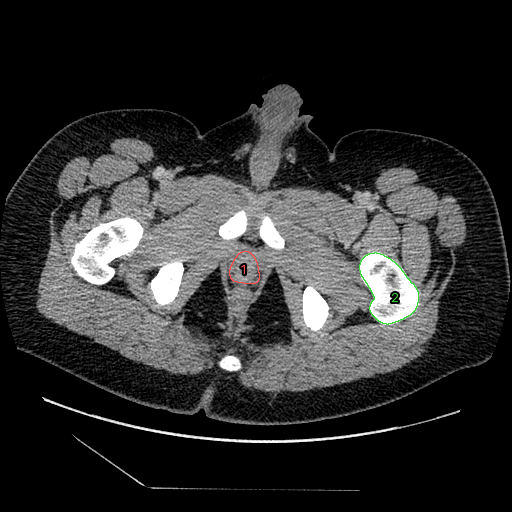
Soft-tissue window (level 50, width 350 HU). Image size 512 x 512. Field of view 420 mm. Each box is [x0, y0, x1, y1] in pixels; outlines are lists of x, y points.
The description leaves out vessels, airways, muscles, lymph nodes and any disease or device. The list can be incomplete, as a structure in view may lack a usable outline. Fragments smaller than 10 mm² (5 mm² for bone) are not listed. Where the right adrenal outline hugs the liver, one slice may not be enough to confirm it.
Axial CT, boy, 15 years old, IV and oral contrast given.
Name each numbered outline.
1: prostate
2: left proximal femur
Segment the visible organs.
[{"structure": "rectum", "location": ["outline 236,286 242,286 247,288 252,293 247,305 240,312 234,311 230,304 230,293 232,289"]},
{"structure": "prostate", "location": ["outline 242,251 250,252 257,262 259,279 255,283 237,282 233,281 230,278 230,266 237,254"]},
{"structure": "right proximal femur", "location": ["outline 120,218 132,218 142,225 143,232 137,246 130,252 110,261 114,274 108,281 104,283 88,281 72,265 71,259 76,245 96,226"]},
{"structure": "left proximal femur", "location": ["outline 374,252 383,254 394,261 418,291 418,302 415,310 403,319 388,324 378,321 371,314 369,306 374,297 359,270 361,259 365,255"]},
{"structure": "other bones", "location": ["outline 180,261 183,266 183,272 178,292 170,302 160,304 153,296 151,282 162,267 169,263", "outline 241,211 244,212 246,217 245,230 239,235 229,239 226,239 221,236 219,233 220,226", "outline 227,356 232,356 238,361 239,367 237,369 230,370 221,366 220,363", "outline 265,217 269,218 276,231 283,239 283,247 272,247 268,245 261,237 260,227", "outline 308,286 311,286 322,297 328,306 328,315 323,325 317,330 313,330 307,326 303,319 302,299 304,290"]},
{"structure": "skin surface", "location": ["outline 278,85 290,86 297,92 312,130 327,144 358,130 407,132 445,142 465,154 478,167 495,200 510,262 510,291 497,338 487,359 374,409 299,425 262,426 226,423 202,413 184,415 140,405 23,351 14,338 1,290 1,222 10,190 40,148 68,124 107,110 166,110 183,116 201,130 209,130 239,116"]}]